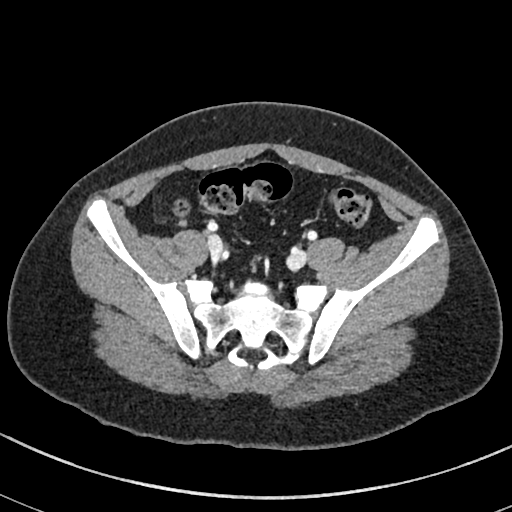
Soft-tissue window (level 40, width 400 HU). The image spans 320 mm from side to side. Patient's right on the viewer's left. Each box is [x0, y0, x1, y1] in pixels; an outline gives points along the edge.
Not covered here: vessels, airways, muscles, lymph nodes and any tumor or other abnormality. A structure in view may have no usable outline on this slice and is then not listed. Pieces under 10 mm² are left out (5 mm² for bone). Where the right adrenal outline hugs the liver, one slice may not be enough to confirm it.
Axial CT image, girl, 10 years old, contrast given.
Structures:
- Large intestine: [171, 198, 190, 226]; outline 264,160 283,164 291,171 293,187 284,198 269,202 247,199 240,209 232,214 211,211 198,201 196,186 208,172 217,168 243,166; [330, 186, 372, 229]; 21.6 cm²
- Bones: outline 96,200 105,202 121,242 147,276 160,284 174,281 176,283 176,289 185,299 197,335 199,348 197,357 192,357 181,348 160,303 144,278 128,265 100,235 87,214 88,209; outline 193,279 211,282 209,302 215,305 228,304 246,296 245,286 248,283 263,285 266,288 264,295 270,301 290,311 298,309 298,287 325,286 326,293 318,306 308,313 311,325 303,337 298,356 290,363 280,362 261,369 258,365 268,357 266,350 279,359 289,353 284,338 271,329 259,346 248,346 241,332 234,327 214,347 209,348 208,329 195,316 197,304 190,298 185,283; [228, 348, 247, 366]; outline 426,217 433,220 435,224 437,241 403,269 371,289 356,303 338,328 326,352 318,360 311,363 309,361 310,346 316,323 323,308 336,290 358,290 375,279 391,265 413,235 420,220
- Skin surface: outline 247,101 314,106 354,118 396,144 454,204 489,269 502,318 503,336 497,365 476,393 394,433 344,449 299,453 213,444 174,445 130,435 52,397 20,370 10,351 6,326 10,287 24,250 61,198 86,174 165,122 201,108